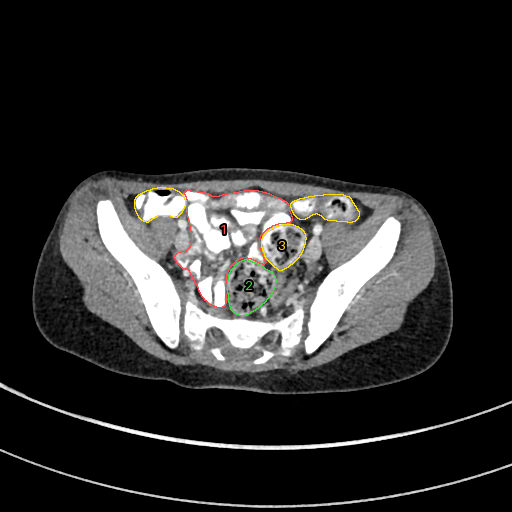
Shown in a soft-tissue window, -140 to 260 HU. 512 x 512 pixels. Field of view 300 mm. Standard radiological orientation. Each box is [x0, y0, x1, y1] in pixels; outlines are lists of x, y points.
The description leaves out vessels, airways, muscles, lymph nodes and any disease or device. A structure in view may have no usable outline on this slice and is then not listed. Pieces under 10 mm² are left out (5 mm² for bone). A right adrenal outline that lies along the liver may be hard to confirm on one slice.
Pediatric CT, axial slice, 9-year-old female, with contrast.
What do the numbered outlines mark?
1: small bowel
2: rectum
3: large bowel
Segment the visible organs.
Small bowel: outline 186,190 212,196 258,190 289,205 292,220 273,225 260,236 259,247 266,262 262,264 243,257 229,268 225,284 226,303 222,307 204,300 189,271 174,258 177,252 186,250 191,244
Large bowel: [134, 187, 185, 222]; [261, 224, 306, 270]; [290, 194, 359, 222]
Rectum: [227, 259, 276, 315]
Bone: outline 104,200 111,202 128,237 165,271 173,284 180,302 179,334 174,347 166,344 156,333 135,282 101,238 97,205; outline 189,301 205,314 220,319 243,319 271,324 289,317 300,307 303,317 301,330 298,334 299,341 288,349 289,354 284,355 282,353 284,350 282,347 282,333 277,329 270,329 249,347 241,348 233,345 225,333 214,325 205,330 202,342 198,339 193,340 184,331 186,304; [212, 349, 224, 360]; [254, 351, 273, 364]; outline 389,217 394,218 400,225 392,256 356,292 329,335 308,353 305,340 310,334 308,328 310,308 319,287 330,272 359,253
Body surface (skin): outline 213,168 299,172 395,188 416,199 435,225 451,279 452,327 447,345 438,359 423,372 382,387 317,395 263,395 218,388 187,389 163,381 127,377 92,365 48,342 34,319 34,275 44,243 72,191 89,176 108,170 172,174